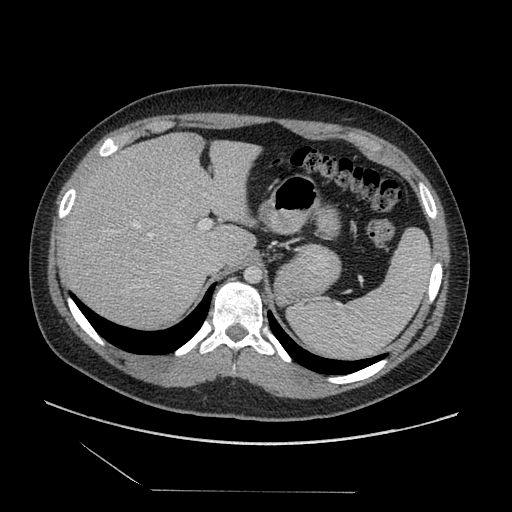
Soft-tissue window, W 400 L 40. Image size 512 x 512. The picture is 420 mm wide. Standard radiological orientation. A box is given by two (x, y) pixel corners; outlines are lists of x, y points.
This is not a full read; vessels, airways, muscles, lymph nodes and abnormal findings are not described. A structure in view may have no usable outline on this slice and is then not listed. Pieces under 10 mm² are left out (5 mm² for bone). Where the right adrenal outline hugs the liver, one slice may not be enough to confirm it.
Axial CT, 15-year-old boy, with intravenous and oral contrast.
On this slice:
- Liver: outline (175, 132) (193, 133) (202, 138) (203, 147) (198, 160) (210, 177) (214, 175) (210, 158) (213, 140) (233, 140) (261, 147) (247, 171) (244, 188) (245, 208) (254, 219) (254, 224) (245, 231) (255, 238) (255, 244) (238, 262) (211, 272) (204, 279) (195, 300) (177, 318) (154, 329) (137, 329) (99, 314) (70, 287) (62, 266) (62, 229) (81, 183) (100, 163) (125, 148)
- Right lung: outline (209, 290) (211, 290) (209, 306) (199, 328) (182, 345) (166, 353) (134, 353) (111, 343) (94, 328) (77, 305) (79, 301) (98, 316) (118, 326) (142, 332) (156, 332) (179, 324) (196, 308)
- Spinal canal: (226, 323)-(247, 340)
- Stomach: outline (296, 173) (312, 178) (317, 184) (323, 203) (339, 210) (341, 224) (337, 236) (333, 239) (326, 239) (318, 235) (314, 231) (316, 224) (308, 219) (305, 219) (292, 233) (286, 235) (274, 233) (258, 221) (257, 208) (269, 198) (277, 184); outline (308, 243) (336, 252) (341, 258) (340, 275) (324, 292) (289, 301) (279, 306) (273, 297) (276, 273) (300, 246)
- Large intestine: outline (300, 144) (310, 144) (327, 155) (346, 156) (357, 165) (373, 168) (386, 178) (397, 179) (404, 191) (402, 200) (389, 212) (375, 211) (369, 204) (363, 203) (359, 195) (352, 193) (345, 186) (335, 185) (331, 178) (323, 177) (316, 171) (308, 171) (305, 167) (287, 163) (279, 163) (269, 168) (267, 166) (270, 158) (284, 158); (367, 218)-(395, 250)
- Left lung: outline (270, 316) (275, 319) (279, 327) (298, 346) (314, 356) (326, 358) (328, 360) (339, 360) (342, 362) (355, 362) (357, 360) (365, 360) (376, 357) (377, 359) (360, 369) (356, 369) (348, 373) (323, 373) (321, 371) (309, 369) (297, 361) (284, 348) (270, 326)
- Spleen: outline (411, 226) (420, 228) (427, 237) (430, 269) (421, 301) (405, 326) (383, 348) (365, 358) (330, 358) (307, 348) (290, 325) (286, 307) (309, 300) (341, 306) (376, 289) (386, 277) (402, 234)
- Bones: outline (72, 188) (75, 192) (73, 203) (69, 211) (61, 217) (59, 211) (61, 201) (65, 194); outline (69, 299) (74, 303) (83, 315) (102, 343) (99, 343) (94, 339) (76, 321) (69, 306); (100, 139)-(117, 155); outline (205, 322) (207, 322) (210, 327) (209, 331) (189, 351) (184, 354) (177, 355) (177, 350) (187, 343) (200, 330); outline (231, 282) (249, 286) (258, 294) (261, 301) (259, 335) (271, 346) (273, 353) (260, 353) (251, 345) (236, 347) (225, 343) (220, 343) (209, 351) (201, 352) (202, 343) (215, 330) (213, 318) (216, 296) (221, 288) with a hole (236, 320) (244, 325) (249, 333) (242, 340) (234, 343) (225, 334) (224, 330); outline (269, 333) (277, 340) (285, 351) (289, 357) (289, 361) (285, 361) (279, 355) (275, 346) (268, 336); outline (381, 361) (385, 361) (385, 363) (379, 370) (361, 380) (345, 383) (335, 383) (330, 380) (330, 378) (347, 376); outline (420, 185) (426, 186) (431, 192) (431, 197) (436, 209) (436, 213) (433, 217) (428, 215) (422, 200) (418, 195); (428, 264)-(441, 300)
- Skin surface: outline (203, 84) (255, 84) (354, 100) (398, 118) (425, 143) (437, 161) (461, 215) (469, 250) (469, 281) (453, 341) (439, 364) (424, 379) (384, 401) (331, 419) (299, 423) (209, 419) (169, 413) (123, 397) (69, 366) (50, 348) (32, 305) (28, 259) (36, 211) (52, 175) (72, 147) (117, 110) (157, 92)